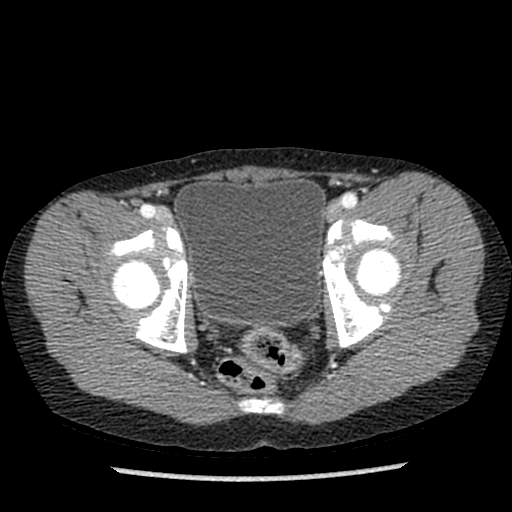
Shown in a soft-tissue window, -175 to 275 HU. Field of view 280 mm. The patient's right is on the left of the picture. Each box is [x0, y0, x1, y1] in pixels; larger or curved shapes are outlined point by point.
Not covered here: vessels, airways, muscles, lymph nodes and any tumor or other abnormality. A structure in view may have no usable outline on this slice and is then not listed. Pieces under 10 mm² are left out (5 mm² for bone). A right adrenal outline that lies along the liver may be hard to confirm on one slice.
Axial CT, male, 12 years old, IV and oral contrast given.
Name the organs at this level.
Right femoral head, urinary bladder, rectum, large intestine and left femoral head.
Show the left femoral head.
Outline 373,250 387,252 394,257 399,267 398,277 395,284 386,291 370,292 364,289 358,282 358,270 362,258 366,253.
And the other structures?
- Right femoral head: outline 134,261 143,262 151,269 158,287 158,292 154,300 141,307 132,307 124,304 117,298 113,289 113,278 117,269 127,262
- Urinary bladder: outline 296,179 316,184 324,195 319,253 320,297 316,306 293,323 277,325 245,325 204,313 194,297 188,246 175,214 174,205 179,192 197,182 260,184
- Rectum: outline 229,356 242,358 271,373 277,380 276,391 270,395 241,394 225,386 218,378 217,365 222,358
- Large intestine: outline 253,328 274,330 280,333 288,342 294,343 299,348 302,356 299,365 292,371 279,374 247,357 241,349 241,337 247,330
- Other bones: outline 150,229 153,232 151,235 154,239 154,246 150,251 146,247 142,247 126,251 121,255 116,255 113,252 114,246 120,241 131,239; outline 168,227 173,228 178,233 182,244 180,256 187,265 184,314 186,351 184,352 159,348 136,337 139,322 161,303 164,291 170,288 170,279 163,265 163,259 165,257 171,260 181,258 177,255 176,250 167,244 166,231 163,228; outline 255,398 277,399 282,403 283,408 279,413 261,414 246,411 240,405 240,403 243,401; outline 348,244 351,245 351,248 346,247 339,254 345,258 343,264 346,277 359,299 378,310 383,317 378,327 358,341 343,347 339,343 322,263 328,251 334,250 337,246; [327, 220, 342, 244]; outline 357,219 371,224 385,226 385,230 389,233 389,235 382,239 363,238 358,243 355,243 351,233 352,226 350,224
- Skin surface: outline 266,147 311,148 383,156 419,164 455,184 486,210 510,249 510,298 489,359 470,394 459,405 437,417 362,441 317,449 260,449 238,453 192,451 131,441 79,425 55,412 40,393 22,359 1,298 1,266 22,227 58,194 94,176 208,150